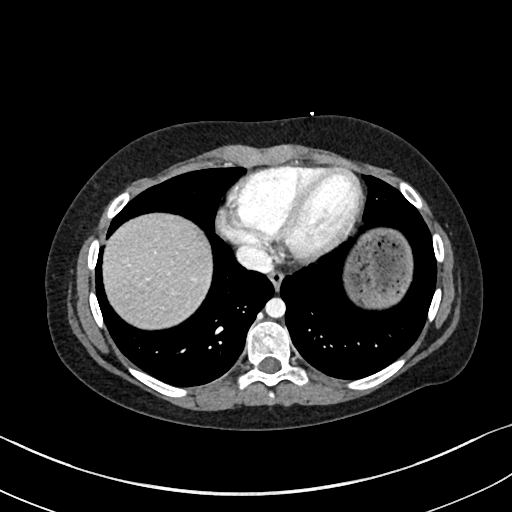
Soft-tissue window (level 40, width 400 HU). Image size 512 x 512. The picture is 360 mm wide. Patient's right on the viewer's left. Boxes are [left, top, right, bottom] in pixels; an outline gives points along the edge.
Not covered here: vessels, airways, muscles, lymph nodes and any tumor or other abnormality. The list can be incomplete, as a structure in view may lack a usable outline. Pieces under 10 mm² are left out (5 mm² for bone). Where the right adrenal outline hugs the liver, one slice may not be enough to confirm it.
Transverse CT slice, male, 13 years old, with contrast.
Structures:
[{"structure": "spinal canal", "location": ["outline 269,357 274,358 278,362 278,368 273,372 266,372 263,371 261,368 262,362"]},
{"structure": "right lung", "location": ["outline 231,166 241,166 245,173 231,187 217,212 216,233 230,245 240,264 269,279 274,294 257,314 247,332 241,354 227,372 200,386 171,385 135,366 112,341 95,293 96,267 101,257 107,298 128,323 153,330 173,326 187,318 205,297 212,277 212,255 203,232 189,220 170,213 140,215 122,224 109,236 108,227 134,196 154,184 190,170"]},
{"structure": "left lung", "location": ["outline 368,176 394,188 419,213 431,237 435,286 423,326 415,340 377,371 346,379 315,367 298,350 286,324 286,302 280,288 286,277 316,266 348,246 339,268 339,279 343,294 354,307 370,313 385,312 405,298 414,280 414,251 399,228 381,224 366,226 364,212 368,185 365,178"]},
{"structure": "heart", "location": ["outline 273,166 344,168 354,174 362,190 363,209 356,225 336,245 305,266 283,265 261,247 231,242 215,228 218,210 226,203 226,197 236,182 252,172"]},
{"structure": "esophagus", "location": ["[270, 270, 282, 283]"]},
{"structure": "liver", "location": ["outline 153,213 175,214 197,226 207,241 212,258 211,280 199,305 179,323 155,330 136,327 121,316 110,302 103,280 104,253 109,238 126,221"]},
{"structure": "stomach", "location": ["outline 379,227 396,230 407,240 413,262 412,277 407,290 395,304 385,308 362,308 351,300 346,291 343,282 344,265 359,237 366,230"]},
{"structure": "skeleton", "location": ["outline 94,241 98,243 97,258 93,268 90,268 88,266 88,252 91,244", "outline 91,294 93,294 97,300 97,304 101,313 101,325 99,325 96,322 90,307 89,298", "outline 126,193 128,196 127,202 113,216 109,217 108,210 113,201 122,194", "outline 131,369 141,372 174,388 184,390 185,393 178,397 161,393 139,380 132,374 130,371", "outline 264,322 277,324 286,331 289,342 287,362 291,367 300,368 305,372 307,382 303,385 297,385 290,379 281,379 275,384 267,385 257,379 244,387 240,387 240,378 253,369 256,368 261,372 273,374 282,368 281,362 272,355 265,356 256,365 250,360 248,352 249,332", "[269, 393, 273, 397]", "outline 401,360 403,361 402,365 393,374 376,385 363,389 350,387 349,385 351,383 371,376 395,362", "outline 403,183 409,186 418,196 421,201 421,205 419,207 417,207 409,201 403,194 400,188 401,184", "outline 437,290 440,291 441,296 437,311 433,318 430,319 428,313 432,299", "outline 436,234 439,236 443,244 443,258 440,261 437,259 434,252 433,238"]},
{"structure": "outer skin contour", "location": ["outline 312,115 357,118 394,133 430,162 455,196 473,236 483,280 479,330 464,367 447,381 422,387 362,413 316,425 266,431 197,427 158,419 123,407 83,383 64,364 52,341 45,278 48,255 58,226 91,176 125,145 168,126 208,120 263,122"]}]